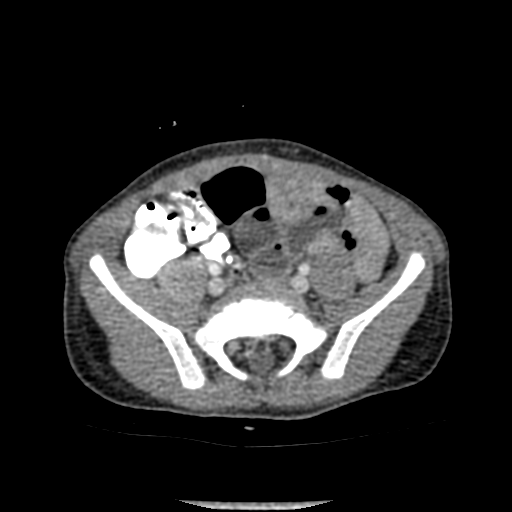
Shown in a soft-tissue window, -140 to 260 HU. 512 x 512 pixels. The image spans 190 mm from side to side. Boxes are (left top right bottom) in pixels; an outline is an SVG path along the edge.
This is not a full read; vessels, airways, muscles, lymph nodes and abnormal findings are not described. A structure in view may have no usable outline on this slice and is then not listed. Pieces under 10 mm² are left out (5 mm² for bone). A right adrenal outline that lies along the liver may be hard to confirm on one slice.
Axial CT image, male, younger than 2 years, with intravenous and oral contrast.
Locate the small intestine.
Outline M272 171L338 182L361 194L377 209L391 243L376 281L363 283L343 262L312 264L301 258L281 280H250L243 272L233 275L219 262L195 251L172 259L149 278H139L128 269L123 246L142 204L193 185L203 207L221 228L228 229L268 205L270 191L265 175Z.
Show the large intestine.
Outline M236 164H249L263 173L267 201L262 206L247 212L236 222L224 227L201 198L198 185L214 172Z.
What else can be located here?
- Skeleton: outline M95 255H99L102 258L119 288L134 303L155 318L177 328L181 332L204 377V382L200 387L192 389L182 384L176 364L163 340L151 327L122 304L106 288L91 268L90 260Z; outline M243 299L279 301L294 313H301L326 335L317 347L303 355L296 365L283 375L279 372L290 362L296 350V342L290 336L269 333L229 339L222 345V349L232 366L246 376L240 379L221 367L196 341L195 336L225 306Z; outline M413 253H418L423 259V268L412 282L380 310L359 333L347 357L342 375L338 378H327L324 376L322 373L323 365L342 325L370 308L396 284Z
- Outer skin contour: outline M255 138L289 140L325 152L399 191L433 219L447 243L452 300L450 333L439 361L413 385L300 420L260 422L191 417L131 409L104 399L77 376L65 348L63 266L70 238L99 206L157 162L196 146Z